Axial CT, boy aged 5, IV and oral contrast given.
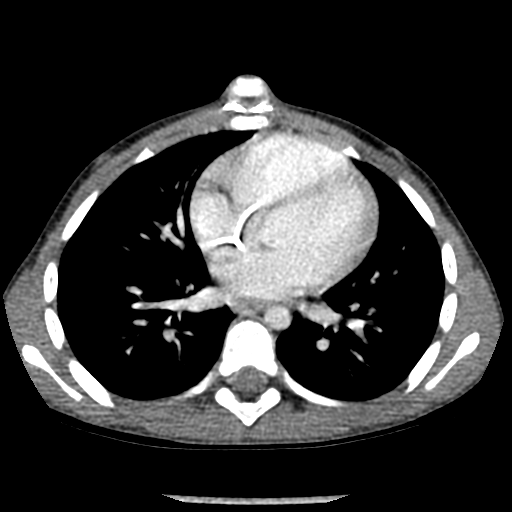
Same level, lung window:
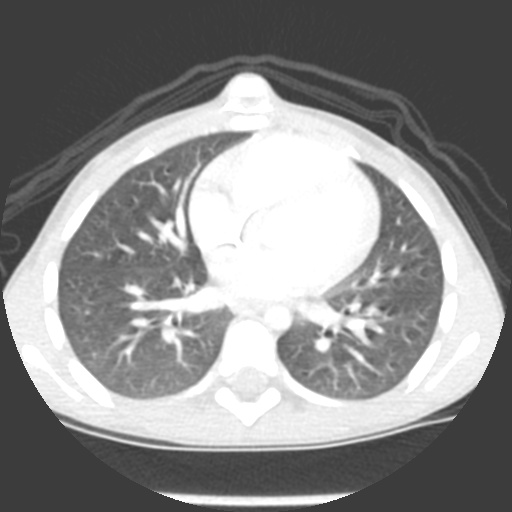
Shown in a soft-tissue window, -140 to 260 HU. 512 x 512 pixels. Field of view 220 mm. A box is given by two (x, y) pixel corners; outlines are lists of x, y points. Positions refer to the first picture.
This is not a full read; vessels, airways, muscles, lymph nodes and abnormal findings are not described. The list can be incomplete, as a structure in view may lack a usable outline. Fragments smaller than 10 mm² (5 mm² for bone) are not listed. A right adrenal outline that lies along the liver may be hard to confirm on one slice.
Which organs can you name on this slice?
Right lung, heart, vertebral canal, esophagus and left lung.
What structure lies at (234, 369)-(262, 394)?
Vertebral canal.
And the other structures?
- Right lung: outline (222, 131) (248, 132) (249, 136) (217, 155) (203, 168) (189, 195) (186, 211) (182, 196) (173, 221) (153, 223) (162, 242) (168, 241) (182, 251) (186, 247) (188, 225) (205, 264) (207, 281) (198, 288) (190, 282) (180, 297) (160, 300) (146, 300) (144, 291) (137, 285) (125, 287) (136, 298) (130, 304) (132, 309) (167, 311) (161, 336) (175, 346) (178, 355) (182, 350) (179, 336) (193, 334) (189, 329) (175, 327) (172, 324) (174, 318) (180, 321) (185, 313) (198, 314) (226, 308) (232, 318) (225, 330) (221, 349) (207, 372) (186, 389) (146, 399) (121, 395) (104, 386) (81, 363) (66, 336) (58, 313) (58, 270) (62, 254) (99, 197) (127, 170) (176, 144) with a hole (138, 317) (145, 318) (148, 324) (142, 328) (135, 326) (132, 321)
- Heart: outline (262, 131) (297, 134) (333, 148) (357, 168) (377, 200) (375, 236) (360, 261) (320, 294) (301, 302) (244, 298) (227, 290) (211, 274) (192, 227) (190, 201) (203, 171) (226, 151)
- Esophagus: (234, 300)-(265, 314)
- Left lung: outline (361, 162) (390, 179) (429, 228) (439, 248) (443, 294) (433, 335) (407, 375) (394, 387) (375, 397) (341, 399) (318, 393) (298, 382) (279, 359) (276, 342) (294, 321) (302, 320) (334, 333) (343, 326) (364, 343) (367, 342) (365, 328) (382, 331) (373, 317) (378, 312) (375, 307) (370, 306) (360, 313) (360, 303) (355, 300) (347, 306) (350, 314) (345, 315) (327, 301) (336, 286) (365, 259) (378, 236) (380, 204) (372, 183) (358, 166) with a hole (321, 336) (330, 340) (330, 346) (324, 352) (315, 347) (315, 341)
- Bone: outline (25, 345) (30, 345) (36, 348) (54, 373) (65, 384) (80, 394) (81, 397) (78, 400) (76, 400) (65, 391) (47, 371) (28, 362) (24, 358) (22, 352) (22, 348); (43, 263)-(57, 301); (45, 309)-(63, 348); outline (94, 192) (96, 193) (96, 196) (93, 203) (70, 236) (64, 239) (62, 237) (62, 233) (66, 224) (80, 205); outline (72, 361) (76, 361) (80, 364) (102, 386) (112, 404) (110, 406) (100, 404) (90, 396) (75, 380) (70, 371) (70, 363); (136, 148)-(152, 161); (193, 375)-(210, 392); outline (221, 388) (225, 388) (230, 391) (235, 399) (240, 403) (256, 403) (262, 395) (271, 388) (275, 389) (278, 392) (279, 399) (275, 404) (259, 415) (252, 423) (246, 425) (233, 412) (221, 405) (216, 400) (216, 393); (219, 320)-(277, 375); (231, 116)-(268, 129); outline (284, 372) (295, 383) (318, 396) (330, 400) (332, 403) (329, 405) (318, 403) (295, 392) (285, 380); (341, 146)-(358, 157); outline (401, 181) (403, 181) (412, 188) (426, 204) (432, 213) (434, 225) (429, 224) (420, 214) (401, 187); outline (436, 342) (439, 344) (439, 350) (436, 358) (419, 383) (409, 391) (408, 388) (410, 385) (410, 373) (425, 352); outline (474, 332) (476, 332) (479, 336) (479, 341) (475, 348) (471, 352) (457, 360) (431, 389) (427, 389) (425, 385) (436, 376) (454, 356) (462, 341); (440, 294)-(457, 330); (442, 243)-(457, 283)
- Body surface (skin): outline (246, 76) (261, 80) (294, 104) (337, 116) (380, 138) (419, 166) (446, 199) (479, 254) (501, 309) (499, 332) (482, 373) (455, 400) (410, 422) (334, 441) (293, 445) (193, 445) (129, 435) (84, 423) (55, 409) (37, 388) (18, 350) (2, 296) (64, 193) (92, 160) (125, 136) (154, 121) (199, 106) (234, 80)